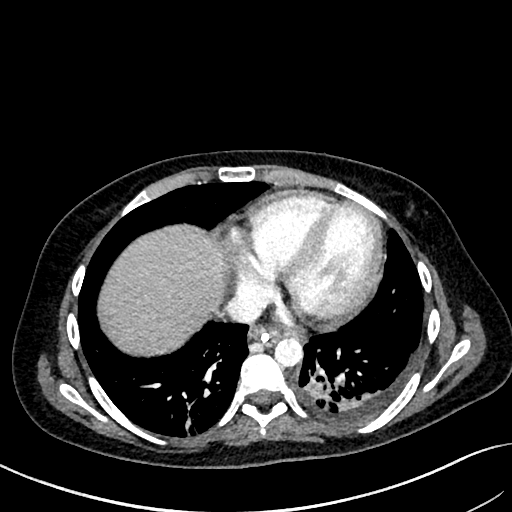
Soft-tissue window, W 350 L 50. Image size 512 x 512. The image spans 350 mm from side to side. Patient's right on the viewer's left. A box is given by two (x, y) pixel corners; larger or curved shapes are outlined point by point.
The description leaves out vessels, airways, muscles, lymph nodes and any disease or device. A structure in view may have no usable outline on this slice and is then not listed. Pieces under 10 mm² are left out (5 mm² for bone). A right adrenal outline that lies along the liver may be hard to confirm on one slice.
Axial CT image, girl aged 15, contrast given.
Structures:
Vertebral canal: (249, 389)-(280, 407). Right lung at outline (252, 181) (262, 182) (265, 186) (263, 191) (210, 229) (175, 223) (138, 236) (114, 260) (103, 280) (96, 304) (100, 328) (120, 351) (130, 356) (148, 358) (169, 354) (210, 321) (247, 326) (248, 353) (241, 364) (233, 397) (218, 420) (205, 431) (185, 437) (149, 431) (134, 423) (116, 406) (92, 373) (83, 354) (77, 302) (88, 263) (114, 224) (142, 204) (187, 185); area 90.2 cm². Left lung at outline (391, 229) (409, 251) (423, 293) (423, 333) (415, 352) (387, 387) (359, 397) (335, 399) (332, 396) (334, 388) (320, 367) (301, 385) (298, 380) (303, 348) (309, 338) (334, 331) (350, 321) (376, 292) (386, 260) (386, 236); area 48.7 cm². Heart: outline (279, 187) (308, 188) (350, 200) (373, 212) (381, 222) (385, 255) (377, 289) (363, 310) (339, 327) (321, 332) (304, 332) (288, 327) (266, 313) (255, 300) (235, 290) (234, 264) (223, 242) (225, 231) (244, 207); area 84.5 cm². Esophagus at (253, 325)-(281, 348); area 2.2 cm². Left breast at (401, 196)-(430, 227); area 3.0 cm². Liver: outline (175, 224) (201, 228) (222, 242) (232, 263) (229, 289) (213, 315) (177, 348) (152, 356) (127, 353) (115, 346) (99, 325) (97, 305) (102, 286) (112, 266) (131, 242); area 61.8 cm². Bone: outline (62, 384) (67, 384) (72, 387) (91, 408) (105, 417) (106, 420) (102, 421) (98, 419) (84, 407) (68, 399) (60, 391) (60, 386); (67, 314)-(79, 347); (72, 266)-(84, 295); outline (90, 378) (93, 378) (98, 383) (111, 402) (133, 426) (164, 443) (156, 443) (146, 439) (115, 420) (102, 407) (94, 395) (89, 382); outline (143, 191) (145, 192) (149, 200) (141, 203) (123, 214) (124, 209); (219, 167)-(254, 181); outline (258, 354) (266, 355) (274, 362) (283, 377) (285, 385) (292, 392) (297, 405) (305, 416) (298, 414) (293, 409) (279, 389) (272, 390) (260, 388) (256, 391) (245, 394) (242, 401) (236, 403) (237, 408) (230, 419) (220, 425) (220, 421) (231, 407) (234, 397) (240, 388) (242, 382) (241, 372) (244, 362) (249, 357); outline (280, 402) (282, 402) (286, 406) (286, 410) (283, 413) (272, 418) (264, 426) (263, 428) (265, 432) (263, 434) (260, 431) (262, 428) (259, 423) (253, 417) (242, 411) (242, 406) (244, 404) (249, 404) (254, 406) (260, 414) (267, 415) (272, 411) (273, 407); outline (338, 184) (370, 201) (379, 208) (385, 217) (377, 214) (360, 203) (336, 191) (335, 188); outline (415, 374) (419, 375) (419, 381) (415, 391) (406, 404) (391, 419) (380, 427) (366, 432) (359, 431) (378, 418) (387, 409) (399, 396) (407, 383); (418, 262)-(431, 291); outline (463, 340) (469, 341) (469, 348) (467, 351) (462, 356) (450, 363) (443, 371) (435, 384) (430, 389) (425, 391) (424, 387) (439, 373) (450, 358) (455, 346); (427, 310)-(439, 342). Body surface (skin) at outline (224, 150) (300, 150) (331, 154) (389, 170) (427, 192) (442, 208) (470, 257) (510, 315) (510, 379) (471, 405) (385, 445) (339, 457) (307, 458) (242, 469) (179, 469) (133, 463) (71, 445) (39, 427) (24, 409) (16, 392) (12, 349) (36, 264) (53, 229) (82, 200) (129, 172) (168, 158).